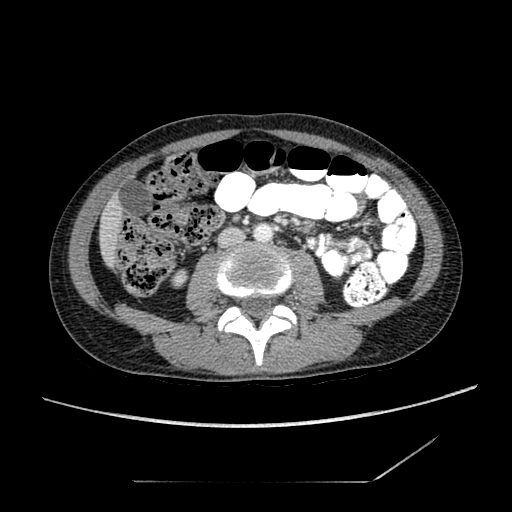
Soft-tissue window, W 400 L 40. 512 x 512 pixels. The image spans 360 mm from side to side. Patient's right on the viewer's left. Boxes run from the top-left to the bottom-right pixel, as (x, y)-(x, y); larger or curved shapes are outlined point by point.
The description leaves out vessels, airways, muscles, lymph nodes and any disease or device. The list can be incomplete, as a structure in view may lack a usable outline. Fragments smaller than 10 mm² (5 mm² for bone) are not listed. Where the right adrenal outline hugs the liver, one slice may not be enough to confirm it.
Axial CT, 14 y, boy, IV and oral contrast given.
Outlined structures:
Liver: outline (116, 190) (117, 202) (121, 207) (122, 212) (114, 245) (114, 266) (111, 267) (106, 263) (101, 255) (99, 245) (99, 232) (102, 211) (109, 198). Large intestine at outline (189, 151) (197, 151) (200, 167) (213, 180) (210, 191) (195, 196) (194, 200) (217, 206) (225, 216) (216, 232) (200, 245) (194, 247) (175, 241) (174, 266) (150, 293) (133, 295) (125, 290) (122, 274) (115, 267) (122, 218) (127, 215) (147, 221) (152, 209) (147, 175) (158, 170) (171, 154); outline (366, 261) (371, 261) (374, 263) (377, 271) (386, 283) (387, 292) (384, 297) (373, 303) (354, 307) (344, 299) (342, 294) (343, 289) (346, 281) (356, 266). Gallbladder at outline (132, 179) (142, 183) (148, 188) (150, 192) (150, 206) (148, 210) (141, 215) (132, 215) (128, 213) (120, 205) (118, 199) (118, 192) (121, 186) (128, 180). The right kidney is at outline (179, 268) (185, 268) (189, 273) (189, 278) (182, 287) (175, 288) (171, 284) (171, 278). Small intestine: outline (228, 138) (264, 139) (289, 148) (295, 145) (322, 148) (353, 158) (383, 178) (408, 205) (417, 224) (415, 245) (407, 257) (404, 273) (388, 284) (376, 261) (368, 258) (336, 278) (305, 246) (309, 229) (317, 234) (329, 234) (339, 243) (350, 237) (363, 238) (377, 256) (383, 246) (386, 224) (379, 218) (377, 201) (373, 198) (367, 201) (357, 217) (344, 221) (321, 220) (283, 211) (261, 216) (247, 209) (228, 211) (219, 206) (213, 198) (214, 179) (200, 164) (199, 151) (206, 144). Bones: outline (228, 260) (231, 261) (231, 266) (224, 273) (226, 279) (231, 283) (233, 287) (241, 286) (244, 288) (253, 288) (254, 290) (252, 293) (245, 296) (237, 296) (225, 293) (220, 289) (217, 281) (218, 273) (221, 269) (222, 264); outline (278, 305) (285, 306) (292, 311) (296, 319) (295, 323) (287, 317) (278, 317) (289, 322) (291, 325) (287, 329) (276, 332) (268, 338) (264, 346) (262, 360) (259, 365) (256, 362) (252, 345) (245, 336) (235, 332) (227, 332) (223, 328) (220, 330) (218, 329) (218, 321) (221, 316) (229, 308) (236, 307) (250, 322) (253, 328) (258, 331) (264, 322) (274, 314) (272, 312); outline (286, 264) (288, 265) (288, 268) (290, 270) (291, 279) (290, 283) (285, 289) (276, 293) (262, 293) (258, 291) (262, 289) (273, 290) (278, 280) (284, 275). The skin surface is at outline (280, 112) (326, 118) (370, 136) (409, 164) (435, 190) (457, 230) (463, 263) (457, 299) (441, 330) (420, 350) (393, 363) (316, 377) (272, 381) (191, 381) (150, 374) (136, 375) (105, 365) (87, 354) (70, 336) (58, 316) (48, 275) (56, 227) (77, 190) (123, 147) (170, 122) (210, 114).